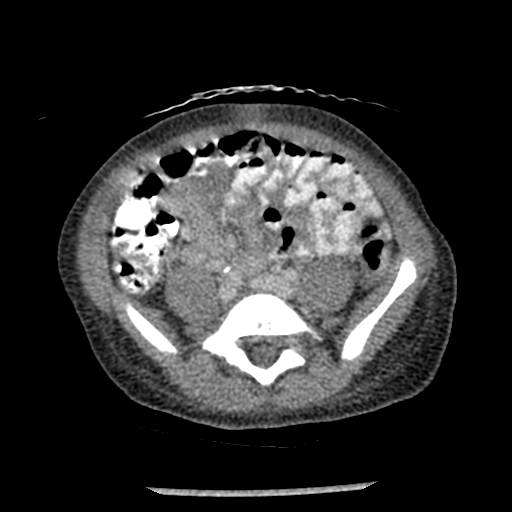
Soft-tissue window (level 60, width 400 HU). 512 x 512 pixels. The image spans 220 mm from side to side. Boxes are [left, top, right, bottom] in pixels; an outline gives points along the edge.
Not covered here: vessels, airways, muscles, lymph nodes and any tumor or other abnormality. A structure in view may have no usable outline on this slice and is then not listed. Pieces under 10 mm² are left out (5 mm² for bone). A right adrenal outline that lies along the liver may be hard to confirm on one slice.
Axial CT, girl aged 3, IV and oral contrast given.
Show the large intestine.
Outline 159,208 173,214 179,222 179,227 169,245 158,288 145,295 132,295 121,288 114,274 109,250 111,227 114,224 128,230 139,230 151,220; [357, 220, 389, 283].
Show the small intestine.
Outline 250,127 263,128 339,152 360,168 384,215 365,216 357,224 353,259 334,255 283,258 265,264 230,265 218,270 185,263 176,265 168,257 182,223 172,210 160,205 138,228 120,225 112,219 118,195 144,163 184,142.
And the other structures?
Skeleton: outline 128,304 160,332 175,348 176,351 161,351 146,339 130,319 126,310; outline 256,294 269,294 282,300 321,338 314,338 307,331 240,336 235,344 250,363 259,368 269,368 282,352 288,349 292,349 303,358 304,362 301,365 284,370 268,384 262,384 251,374 229,363 224,356 203,347 204,341 220,328 233,307 245,297; outline 406,258 413,263 415,268 416,276 414,280 394,299 373,325 360,353 352,359 342,357 345,341 351,331 383,301 394,284 400,266
Outer skin contour: outline 219,99 289,100 329,110 371,138 416,187 451,250 456,270 456,299 441,364 430,383 413,397 338,421 263,430 222,430 180,419 134,401 114,384 101,367 59,275 58,241 66,217 97,169 130,138 162,118 196,104